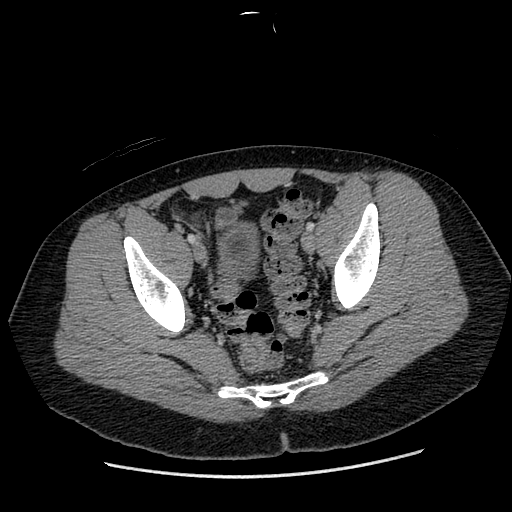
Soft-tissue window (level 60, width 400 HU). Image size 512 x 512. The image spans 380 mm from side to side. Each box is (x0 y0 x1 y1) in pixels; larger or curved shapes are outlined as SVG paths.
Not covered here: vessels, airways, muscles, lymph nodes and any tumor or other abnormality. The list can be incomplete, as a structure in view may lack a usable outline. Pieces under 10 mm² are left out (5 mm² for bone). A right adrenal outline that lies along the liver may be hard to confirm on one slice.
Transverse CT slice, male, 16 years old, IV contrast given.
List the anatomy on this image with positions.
Large intestine at outline M291 186L301 188L317 204L298 237L304 274L312 295L307 328L297 337L261 336L229 341L210 304L212 293L242 279L269 299L260 218L267 208L279 203Z; 48.3 cm². Urinary bladder: outline M236 224L248 225L255 233L258 241L257 257L246 275H240L230 271L222 260L221 246L223 239L226 233Z; 8.4 cm². Rectum at outline M263 338H277L281 341L284 351V362L279 367L251 375L248 374L245 372L240 363V350L246 343L252 340Z; 7.4 cm². The bones are at outline M127 237H131L138 243L148 260L179 290L184 303V324L178 332H173L158 323L144 309L137 298L125 257L124 240Z; outline M317 372H321L327 378V381L304 388L297 393L293 401L288 404H283L280 401L289 394L288 392L272 396L260 395L259 397L262 400L268 401L270 403L268 406L262 408L258 407L247 397L235 396L223 398L218 394V392L225 386L238 389L244 388L246 386H272L293 382Z; outline M371 203L377 210L380 242L378 268L368 291L357 303L347 308L342 305L336 294L334 268L340 255L357 231L366 206Z. Skin surface: outline M267 144L315 146L382 156L429 172L458 193L510 273V293L499 332L477 382L438 411L377 441L346 449L288 453L242 463L186 461L127 447L104 439L57 413L32 379L10 324L20 288L46 237L81 206L140 174L191 156Z.